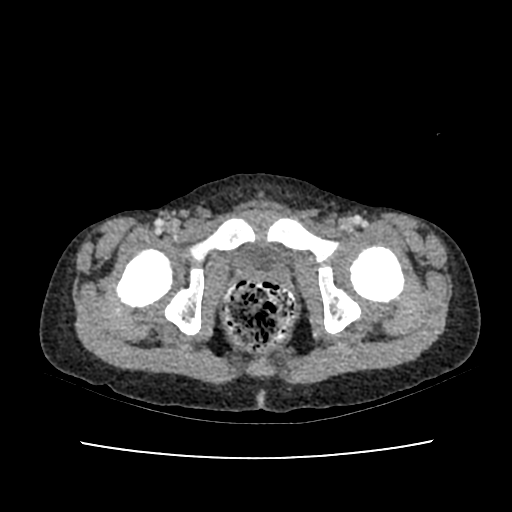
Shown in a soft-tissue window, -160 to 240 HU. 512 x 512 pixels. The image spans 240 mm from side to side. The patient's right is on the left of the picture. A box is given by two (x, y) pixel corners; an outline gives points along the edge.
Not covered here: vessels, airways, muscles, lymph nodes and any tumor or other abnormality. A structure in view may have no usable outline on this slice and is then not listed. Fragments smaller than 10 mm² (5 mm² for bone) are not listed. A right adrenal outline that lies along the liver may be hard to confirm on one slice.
CT, axial slice, male, 3 years old, IV contrast given.
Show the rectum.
Outline (241, 276) (279, 280) (288, 286) (298, 302) (298, 313) (290, 334) (279, 347) (266, 355) (249, 355) (239, 351) (227, 340) (220, 326) (220, 297) (227, 285).
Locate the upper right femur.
Outline (147, 248) (155, 249) (167, 257) (172, 273) (171, 284) (162, 295) (151, 303) (140, 307) (132, 307) (124, 303) (116, 293) (117, 285) (129, 262) (140, 251).
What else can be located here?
Bladder: outline (249, 243) (274, 244) (284, 248) (287, 253) (287, 266) (285, 271) (280, 274) (247, 274) (236, 271) (233, 267) (234, 254) (242, 246)
Upper left femur: outline (373, 246) (381, 246) (390, 250) (397, 258) (403, 273) (404, 286) (401, 293) (388, 302) (373, 301) (360, 296) (350, 281) (349, 269) (352, 262) (362, 250)
Remaining bones: outline (194, 268) (202, 270) (204, 287) (200, 309) (200, 328) (196, 333) (189, 335) (183, 332) (165, 316) (165, 309) (180, 290) (187, 289) (190, 286) (190, 273); outline (233, 218) (243, 220) (252, 229) (254, 234) (253, 241) (245, 241) (236, 247) (228, 250) (222, 250) (214, 247) (209, 249) (201, 259) (199, 260) (195, 258) (191, 251) (192, 248) (205, 241) (226, 221); outline (282, 218) (295, 220) (311, 234) (322, 240) (337, 243) (337, 246) (324, 260) (318, 261) (316, 259) (316, 255) (309, 249) (294, 249) (280, 241) (269, 241) (267, 239) (268, 230) (275, 222); outline (325, 266) (328, 266) (331, 269) (333, 284) (338, 289) (342, 290) (360, 308) (359, 317) (334, 334) (326, 330) (323, 322) (324, 308) (318, 282) (318, 270) (319, 268)
Body surface (skin): outline (243, 173) (275, 174) (303, 180) (350, 200) (412, 214) (444, 231) (468, 264) (479, 304) (479, 332) (466, 360) (443, 375) (381, 399) (344, 407) (286, 413) (232, 413) (156, 405) (80, 380) (55, 367) (42, 348) (40, 317) (54, 269) (72, 240) (89, 226) (115, 214) (156, 207) (209, 182)